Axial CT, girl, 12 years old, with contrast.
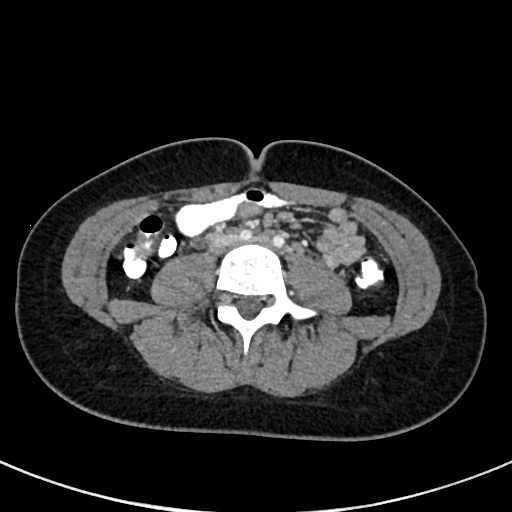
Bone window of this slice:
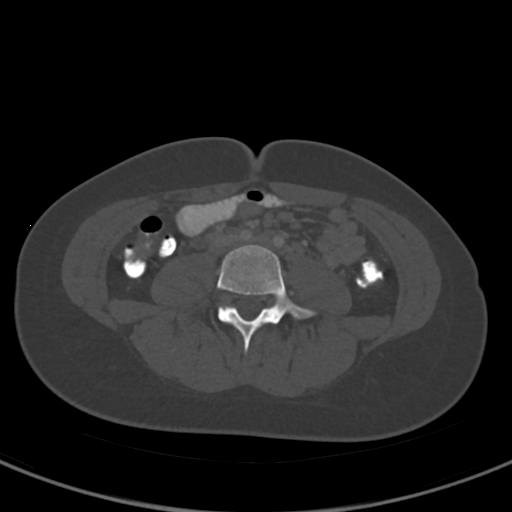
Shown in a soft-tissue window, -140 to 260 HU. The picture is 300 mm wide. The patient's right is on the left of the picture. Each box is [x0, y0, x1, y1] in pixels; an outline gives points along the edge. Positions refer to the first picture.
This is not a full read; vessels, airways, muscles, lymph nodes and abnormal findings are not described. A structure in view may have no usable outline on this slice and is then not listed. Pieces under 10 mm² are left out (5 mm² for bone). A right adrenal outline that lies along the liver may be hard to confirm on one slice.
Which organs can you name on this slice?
Small intestine and large intestine.
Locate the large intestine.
Outline 153,213 160,215 169,227 175,239 175,250 168,258 150,265 141,276 131,278 125,273 122,267 122,250 136,225 144,217; outline 366,254 372,254 378,260 385,273 385,282 382,287 376,291 370,293 361,293 356,287 355,274 360,260.
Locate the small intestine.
Outline 250,186 258,186 279,198 295,203 267,208 261,215 256,217 220,221 194,236 186,236 179,231 174,217 183,205 222,200 237,195; outline 334,207 343,208 347,212 348,218 358,223 357,235 365,237 366,252 350,265 339,264 331,269 318,253 315,241 327,221 329,211.
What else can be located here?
Bones: outline 248,244 267,248 277,256 287,298 297,306 314,313 296,318 287,311 276,324 264,323 252,334 245,352 240,332 232,324 218,318 219,306 233,306 242,318 252,320 263,308 272,306 276,297 272,293 246,295 220,289 216,285 225,256 232,250
Skin surface: outline 207,137 229,138 254,149 282,140 320,142 342,148 398,178 441,215 473,260 487,319 485,344 477,370 466,390 447,410 415,429 364,441 180,432 136,427 97,417 70,404 42,381 24,354 14,311 18,259 36,222 66,193 133,156 171,142